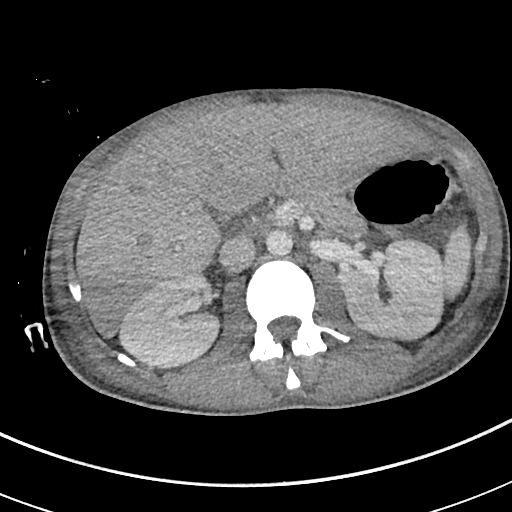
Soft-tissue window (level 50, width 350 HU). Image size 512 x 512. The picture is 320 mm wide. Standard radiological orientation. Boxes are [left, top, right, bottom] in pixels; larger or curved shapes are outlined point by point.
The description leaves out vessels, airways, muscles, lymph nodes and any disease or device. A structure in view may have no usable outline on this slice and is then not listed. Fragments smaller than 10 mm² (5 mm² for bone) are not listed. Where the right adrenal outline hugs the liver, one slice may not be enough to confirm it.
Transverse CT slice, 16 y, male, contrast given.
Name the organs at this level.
Liver, spleen, stomach, pancreas, right kidney and left kidney.
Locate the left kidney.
Outline 404,239 421,242 436,250 442,269 442,315 437,324 418,339 371,335 362,331 352,319 340,286 339,273 344,270 362,272 371,284 374,298 381,304 387,303 394,292 384,275 386,248.
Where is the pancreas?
Outline 310,197 341,198 348,201 355,212 365,222 366,230 364,234 359,239 347,239 321,226 310,213 299,204 301,198.
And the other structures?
Liver: outline 274,104 323,106 388,118 420,130 432,139 434,146 427,152 374,166 340,195 273,194 236,216 219,211 205,201 202,205 204,210 220,229 209,264 199,272 163,279 145,289 129,304 115,334 106,339 102,337 86,310 76,253 87,206 110,167 139,139 163,126 213,112
Spleen: outline 463,224 467,227 470,237 470,263 466,279 459,293 455,298 451,299 446,296 444,289 445,256 452,232
Stomach: outline 420,157 442,163 451,174 453,187 447,203 434,215 415,225 400,229 372,227 351,202 354,187 379,166
Right kidney: outline 193,274 201,276 206,285 201,291 192,293 178,307 176,314 178,318 200,312 215,316 219,328 213,342 198,357 175,367 157,367 140,361 120,342 120,326 126,312 137,298 155,285
Bones: [70, 286, 80, 300]; [118, 354, 134, 365]; outline 277,260 296,265 311,282 314,296 311,314 313,322 346,336 347,341 322,330 319,335 326,346 325,350 311,355 296,355 291,344 297,338 302,322 294,315 284,314 272,319 266,326 273,341 282,347 281,357 250,359 257,322 248,310 248,286 259,267; [286, 369, 299, 389]
Skin surface: outline 304,86 356,90 420,108 455,127 479,153 510,217 510,295 489,338 463,366 430,386 386,401 340,409 196,415 129,403 86,385 67,367 55,349 42,308 42,270 48,230 60,193 71,173 103,140 143,116 180,100 232,89